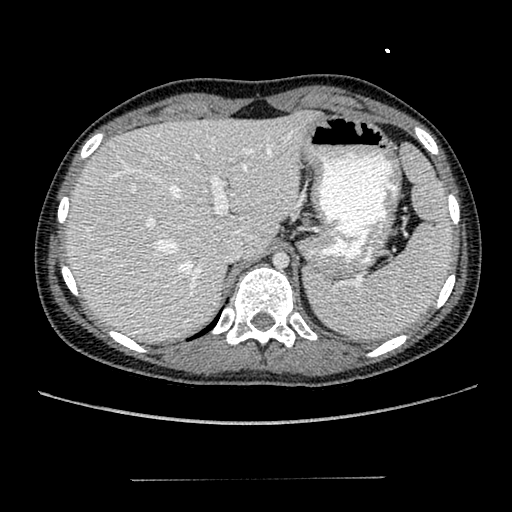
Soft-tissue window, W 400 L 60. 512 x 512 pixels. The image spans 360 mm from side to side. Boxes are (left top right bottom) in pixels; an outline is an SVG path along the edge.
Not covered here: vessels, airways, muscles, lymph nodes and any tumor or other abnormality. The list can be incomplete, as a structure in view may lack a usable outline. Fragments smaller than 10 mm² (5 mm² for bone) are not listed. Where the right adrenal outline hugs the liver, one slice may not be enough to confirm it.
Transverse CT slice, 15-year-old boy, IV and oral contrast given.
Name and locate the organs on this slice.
Liver: outline M309 110L322 114L306 129L300 141L298 199L280 221L274 237L228 267L219 306L205 325L180 339L147 342L110 327L93 313L82 298L70 266L67 225L78 180L101 146L120 134L154 124L202 119L268 120Z. Spinal canal: (252 312 275 331). Stomach at outline M332 114L361 118L377 125L391 143L401 171L397 206L384 246L363 271L340 278L329 277L314 268L296 243L320 229L312 206L314 177L302 157V142L317 120Z. Spleen: outline M404 141L424 155L437 177L447 186L452 228L449 269L433 302L412 324L378 339L349 338L331 330L317 317L302 284L301 267L305 264L331 282L348 284L384 268L402 251L422 223L412 206L414 186L400 163L399 148Z. Pancreas at (301 216 311 226). Bones at (58 197 69 222); outline M65 266L71 272L75 281L77 288L76 294L72 292L64 280L62 268Z; outline M97 134H101L102 136L99 145L89 155L86 157H82L81 150L83 146L88 140Z; outline M111 331H116L133 340L144 351L139 352L130 349L116 341L110 335Z; outline M257 268L277 271L285 276L289 283L293 307L286 316L285 324L295 336L289 347L273 337H269L264 342L249 337L236 344H230L226 336L235 324L233 320L226 330L213 333L226 308L236 312L233 299L238 292L239 283L248 273Z with a hole M258 311H264L274 319V324L265 332L256 329L249 321Z; outline M295 312L298 313L306 321L308 327L315 334L316 338L314 340H310L300 335L293 327L290 322V317Z; outline M400 335L406 337L405 340L397 347L376 356L368 355L383 343Z; outline M416 128L423 130L433 139L437 147L436 153H432L420 141L416 134Z; outline M451 275L454 277V282L451 291L444 303L438 306L437 300L439 297V293L448 277Z; (448 195 459 223). Skin surface at outline M304 74L352 76L386 90L425 117L453 150L471 190L481 234L477 294L461 328L434 351L395 371L326 388L249 386L244 389L241 386L237 389V385H185L105 365L65 343L50 324L40 301L34 245L46 194L60 163L76 139L112 108L168 82L189 78L271 80Z.